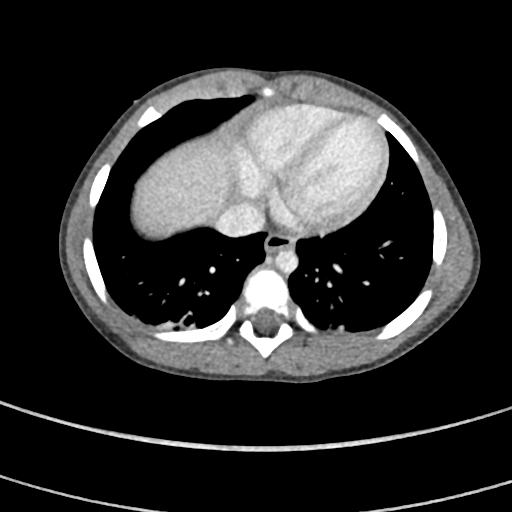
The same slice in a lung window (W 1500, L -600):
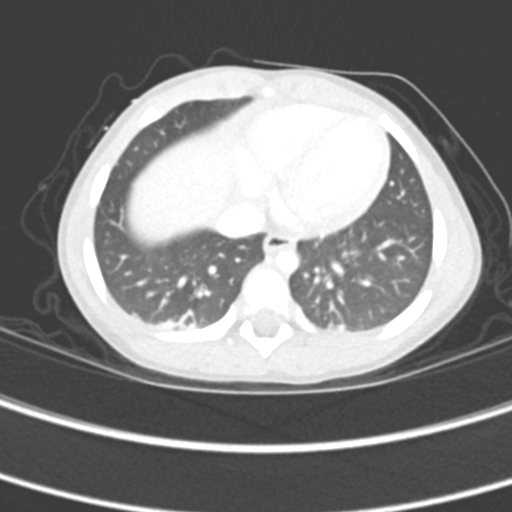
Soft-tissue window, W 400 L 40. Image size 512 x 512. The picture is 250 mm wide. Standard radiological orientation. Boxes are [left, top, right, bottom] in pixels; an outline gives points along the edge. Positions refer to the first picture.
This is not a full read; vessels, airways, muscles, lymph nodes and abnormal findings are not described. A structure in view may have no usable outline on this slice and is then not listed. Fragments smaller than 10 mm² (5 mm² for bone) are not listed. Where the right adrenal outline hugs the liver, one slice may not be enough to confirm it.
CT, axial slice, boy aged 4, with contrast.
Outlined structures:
[{"structure": "right lung", "location": ["outline 246,97 249,102 225,118 158,153 131,182 124,216 129,233 144,246 167,244 199,230 210,230 233,240 262,234 263,258 245,274 237,296 215,321 203,324 204,319 198,320 191,309 176,319 168,317 154,323 145,321 134,311 129,313 112,296 96,256 94,219 110,173 133,138 173,108 193,100 with a hole 201,284 211,293 197,298 193,292"]},
{"structure": "liver", "location": ["outline 206,139 219,142 230,154 232,185 222,212 212,221 169,235 153,236 141,230 134,220 133,204 143,177 165,154 189,142"]},
{"structure": "heart", "location": ["outline 298,103 370,118 379,124 385,139 388,163 381,185 359,214 335,227 314,231 288,229 250,203 234,182 232,148 240,131 254,118 274,107"]},
{"structure": "spinal canal", "location": ["[251, 309, 278, 334]"]},
{"structure": "esophagus", "location": ["[265, 234, 292, 252]"]},
{"structure": "left lung", "location": ["outline 389,136 411,159 429,201 431,260 427,274 411,302 380,325 350,329 330,300 327,310 335,312 339,321 320,326 306,316 290,292 290,277 302,260 298,243 315,239 316,246 367,211 388,179 with a hole 389,237 396,242 381,251 386,257 381,260 375,248 with a hole 352,249 358,252 356,256 341,256 344,250 with a hole 333,259 342,265 342,276 329,265 with a hole 317,265 326,271 321,273 322,276 328,273 332,278 334,287 331,290 321,281 319,284 313,282 313,269"]},
{"structure": "skeleton", "location": ["outline 87,239 91,243 99,272 103,281 105,300 103,300 95,290 86,269 83,248 84,242", "outline 106,164 109,166 107,178 96,203 94,205 91,205 91,186 98,172", "[138, 107, 160, 126]", "outline 232,306 235,309 235,318 233,322 222,335 215,339 184,342 165,340 156,335 165,332 179,332 205,328 221,320 228,313", "outline 246,321 248,321 251,324 252,332 257,338 274,338 278,334 282,324 286,324 290,327 291,335 277,345 267,356 264,357 240,333 240,328", "[245, 270, 287, 315]", "[296, 309, 313, 330]", "outline 383,114 386,115 398,126 408,137 417,154 417,161 410,155 400,142 378,122 378,119", "outline 425,291 430,291 431,294 421,313 406,328 396,335 383,339 378,338 378,336 384,330 385,327 405,311", "[433, 210, 446, 264]"]},
{"structure": "outer skin contour", "location": ["outline 221,67 308,69 338,76 372,91 393,105 433,149 471,218 480,261 477,278 466,300 420,344 376,369 316,383 206,381 172,375 137,363 107,341 84,315 66,283 59,255 62,215 78,176 110,128 141,96 179,76"]}]